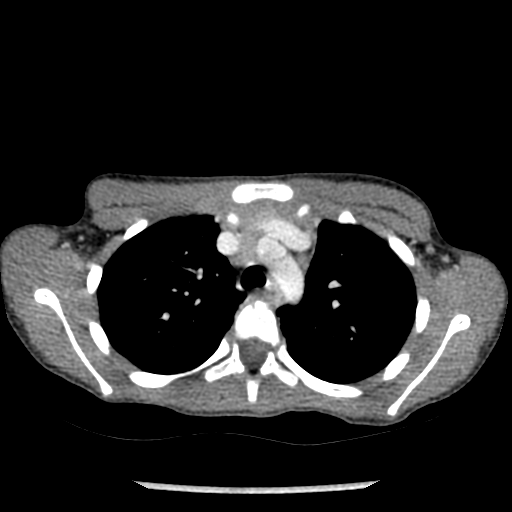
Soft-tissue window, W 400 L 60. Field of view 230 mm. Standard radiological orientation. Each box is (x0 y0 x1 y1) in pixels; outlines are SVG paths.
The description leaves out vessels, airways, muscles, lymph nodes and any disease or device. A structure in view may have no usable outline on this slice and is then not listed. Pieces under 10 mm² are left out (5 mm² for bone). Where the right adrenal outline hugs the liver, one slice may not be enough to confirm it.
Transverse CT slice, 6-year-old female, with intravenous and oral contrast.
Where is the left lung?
Outline M324 221L357 226L377 237L407 269L415 292L413 320L396 353L375 372L342 383L311 373L290 354L278 314L280 308H294L304 298L306 276L318 244V228Z with a hole M331 279H337L342 286L329 290L327 283Z with a hole M351 323L368 346L356 336L351 341L349 339L353 334L348 327Z.
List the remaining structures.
Right lung: outline M201 216L210 217L217 226L215 249L231 267L233 286L244 297L237 304L217 346L206 359L190 369L174 373L148 371L121 353L104 329L98 299L104 269L118 250L141 232L167 220Z with a hole M178 263L201 265L204 268L203 278L194 280L191 273L177 266Z
Spinal canal: (239 339 266 368)
Esophagus: (251 287 283 307)
Bones: outline M40 288L48 289L58 299L63 316L73 334L76 343L90 365L111 388L112 390L110 393L104 394L101 390L99 382L74 349L66 331L64 323L55 310L47 304H42L35 300L34 293L37 289Z; (87 265 101 292); (90 322 108 353); (124 220 147 238); (131 371 174 387); outline M223 339H225L229 347L228 352L209 365L198 369L218 349Z; outline M234 344L238 348V356L239 360L244 367L243 370L240 372L236 370L227 375L208 381L205 377V373L214 366H217L229 358L232 354Z; (233 183 292 203); (235 302 278 345); (247 381 257 402); outline M282 345L284 346L287 354L302 369L312 376L332 384L345 385L355 388L359 393L351 397L329 396L308 387L300 378H298L296 383L291 386L282 381L274 371L263 374L260 369L270 352L274 355V360L281 370L290 373L293 372L278 356L277 353Z; (338 211 355 222); (384 354 408 379); outline M457 314H465L470 319V324L468 327L463 330L455 332L449 338L440 356L431 369L405 397L397 408L396 412L393 415L388 413L389 407L401 396L406 388L423 371L435 355L444 339L451 320Z; (389 236 414 264); (416 299 430 331)
Skin surface: outline M294 172H354L397 182L424 202L449 241L483 256L501 273L510 291L501 326L484 363L460 389L398 422L383 426L357 425L313 412L259 418L199 417L153 405L101 399L40 364L16 334L1 303V236L29 224L72 220L82 207L88 187L98 177L111 173L263 175Z